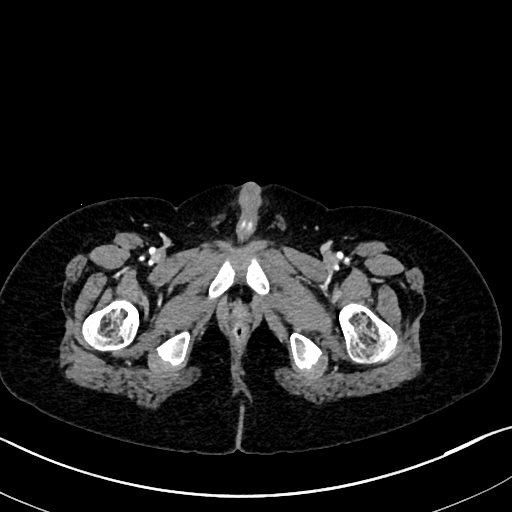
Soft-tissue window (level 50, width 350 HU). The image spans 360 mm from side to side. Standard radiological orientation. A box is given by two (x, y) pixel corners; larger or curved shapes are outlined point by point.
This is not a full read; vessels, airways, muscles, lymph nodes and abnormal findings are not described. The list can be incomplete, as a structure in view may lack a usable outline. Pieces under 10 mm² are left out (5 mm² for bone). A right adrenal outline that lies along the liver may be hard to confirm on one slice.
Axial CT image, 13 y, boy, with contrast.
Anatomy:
Right proximal femur: (82, 301)-(138, 350). Rectum: (233, 319)-(250, 339). Left proximal femur: (339, 304)-(397, 363). Other bones at (157, 332)-(189, 365); outline (226, 262) (229, 263) (233, 270) (233, 280) (231, 284) (219, 295) (212, 297) (209, 292) (210, 285); (246, 260)-(269, 293); (290, 333)-(321, 368). Outer skin contour at outline (250, 182) (284, 186) (334, 208) (373, 206) (402, 212) (425, 220) (450, 236) (479, 270) (499, 314) (501, 349) (489, 379) (477, 391) (451, 407) (380, 437) (304, 453) (253, 455) (236, 452) (216, 457) (147, 449) (81, 431) (44, 415) (1, 384) (1, 283) (28, 247) (51, 225) (75, 210) (104, 200) (147, 196) (181, 202) (214, 186).